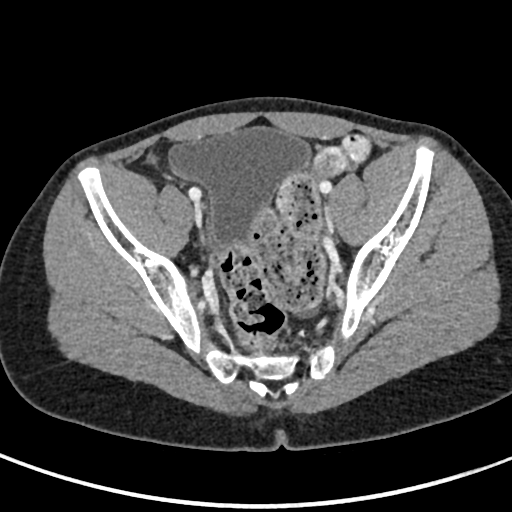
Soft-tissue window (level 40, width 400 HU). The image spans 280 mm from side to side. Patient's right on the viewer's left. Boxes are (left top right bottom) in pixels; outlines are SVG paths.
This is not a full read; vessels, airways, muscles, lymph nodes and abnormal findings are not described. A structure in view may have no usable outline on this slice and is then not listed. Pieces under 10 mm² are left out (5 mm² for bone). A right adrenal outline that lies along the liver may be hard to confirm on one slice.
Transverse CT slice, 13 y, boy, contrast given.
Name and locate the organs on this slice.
| Structure | Location |
|---|---|
| Urinary bladder | outline M260 125L306 141L311 149V158L304 169L289 173L280 180L245 244L218 245L213 238L211 206L206 189L199 182L172 171L168 149L177 143Z |
| Large intestine | outline M350 132L368 136L373 146L357 169L344 171L332 178L325 177L319 183L322 209L319 239L327 255L323 306L309 319L291 315L278 351L251 354L244 349L232 328L227 311L229 303L210 267L208 253L219 248L247 246L282 182L289 176L307 171L321 148L337 146Z |
| Skeleton | outline M86 168H96L99 171L106 197L127 230L143 246L168 259L182 277L199 329V351L187 346L157 306L139 273L104 235L78 177Z; outline M213 350H217L227 355L241 356L244 358L264 356L272 358H296L297 360L288 376L268 379L258 376L248 365L241 363L239 365L240 369L233 379L230 382L224 383L208 366L206 356Z; (250 381 267 396); (285 383 297 394); (311 347 333 379); outline M420 147L427 148L433 156L419 220L385 281L364 306L356 328L346 337L342 332V324L347 306V285L355 258L364 244L389 221L397 209L410 182L416 151Z |
| Outer skin contour | outline M250 96L305 98L432 126L454 138L510 192V400L438 425L368 443L309 451L224 453L127 439L57 419L31 405L1 373V251L58 167L87 146L165 116L204 104Z |